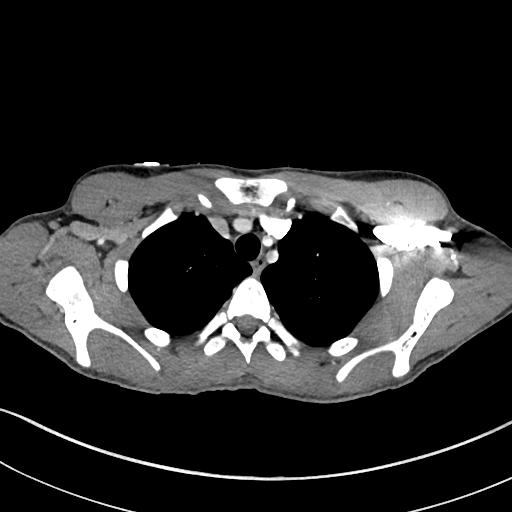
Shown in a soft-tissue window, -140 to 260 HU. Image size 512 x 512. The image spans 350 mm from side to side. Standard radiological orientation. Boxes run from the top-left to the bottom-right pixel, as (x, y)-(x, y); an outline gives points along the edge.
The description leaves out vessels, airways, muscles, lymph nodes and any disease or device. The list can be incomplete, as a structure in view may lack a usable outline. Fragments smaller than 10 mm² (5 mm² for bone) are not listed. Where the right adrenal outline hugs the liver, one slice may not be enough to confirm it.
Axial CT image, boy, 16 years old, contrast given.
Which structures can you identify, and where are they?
[{"structure": "right lung", "location": ["outline (184, 214) (202, 216) (231, 243) (235, 255) (246, 262) (251, 271) (232, 287) (229, 296) (202, 327) (188, 333) (171, 333) (153, 325) (137, 305) (128, 286) (128, 268) (136, 249) (152, 233)"]},
{"structure": "spinal canal", "location": ["(236, 315)-(257, 335)"]},
{"structure": "esophagus", "location": ["(252, 254)-(266, 275)"]},
{"structure": "left lung", "location": ["outline (311, 212) (353, 232) (367, 247) (377, 268) (377, 294) (371, 306) (346, 335) (325, 345) (306, 343) (286, 327) (260, 278) (264, 269) (278, 260) (278, 244) (292, 223)"]},
{"structure": "bones", "location": ["outline (68, 266) (73, 267) (80, 275) (92, 301) (94, 313) (122, 331) (147, 352) (159, 365) (157, 370) (124, 338) (100, 327) (90, 330) (86, 338) (89, 365) (85, 366) (78, 362) (75, 343) (65, 324) (65, 312) (46, 293) (51, 279)", "(115, 260)-(127, 291)", "outline (168, 208) (176, 217) (160, 225) (143, 237) (143, 231) (151, 225)", "(145, 328)-(169, 346)", "(198, 194)-(211, 207)", "outline (248, 278) (253, 278) (261, 285) (269, 305) (269, 317) (279, 324) (295, 340) (295, 343) (287, 345) (266, 321) (247, 313) (235, 315) (231, 318) (228, 318) (227, 316) (224, 322) (200, 341) (200, 335) (214, 318) (222, 312) (226, 315) (227, 314) (235, 291) (240, 284)", "outline (227, 323) (231, 323) (234, 326) (239, 333) (239, 340) (244, 344) (251, 343) (254, 334) (262, 326) (264, 326) (268, 330) (269, 340) (259, 340) (256, 343) (251, 352) (250, 360) (248, 362) (246, 361) (245, 356) (235, 342) (226, 336) (222, 337) (224, 341) (223, 346) (216, 352) (207, 355) (204, 352) (204, 347) (213, 338) (222, 336) (222, 329)", "(215, 178)-(287, 206)", "(267, 343)-(285, 360)", "(287, 198)-(294, 210)", "(329, 337)-(357, 356)", "outline (338, 207) (340, 207) (343, 210) (347, 217) (354, 224) (355, 228) (348, 225) (349, 222) (342, 215) (338, 216) (335, 219) (332, 217)", "outline (433, 278) (446, 281) (453, 290) (453, 297) (447, 305) (434, 314) (414, 344) (408, 358) (408, 370) (402, 375) (395, 376) (392, 370) (396, 355) (390, 349) (382, 349) (362, 358) (339, 381) (336, 377) (338, 372) (350, 360) (397, 340) (409, 328) (413, 323) (415, 307) (420, 294) (426, 284)", "(377, 253)-(393, 295)"]},
{"structure": "skin surface", "location": ["outline (142, 162) (169, 165) (204, 163) (236, 168) (395, 170) (422, 176) (441, 189) (463, 218) (510, 244) (510, 315) (465, 342) (410, 382) (348, 401) (314, 403) (252, 389) (193, 394) (147, 393) (83, 375) (23, 334) (1, 325) (0, 234) (24, 216) (59, 206) (87, 172) (102, 166)"]}]